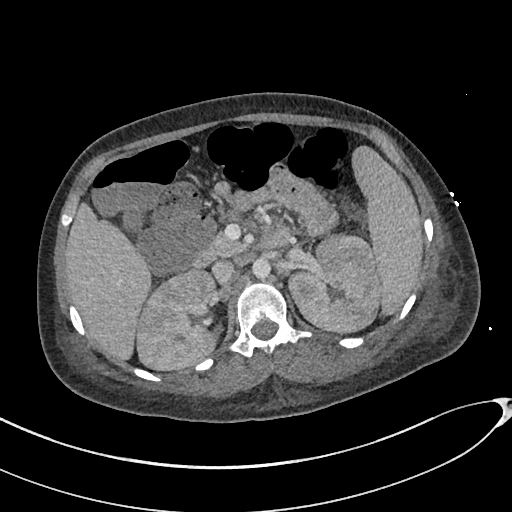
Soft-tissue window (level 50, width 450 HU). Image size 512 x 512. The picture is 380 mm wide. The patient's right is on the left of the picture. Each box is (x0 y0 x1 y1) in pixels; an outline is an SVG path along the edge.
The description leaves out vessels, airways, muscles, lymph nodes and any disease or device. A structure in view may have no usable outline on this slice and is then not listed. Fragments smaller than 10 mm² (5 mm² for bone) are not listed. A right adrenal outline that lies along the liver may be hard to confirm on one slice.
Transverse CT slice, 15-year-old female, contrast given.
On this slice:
Spinal canal at (252 319 276 339). Liver: outline M82 201L98 220L110 222L125 235L149 271L150 286L137 315L133 349L128 359L111 357L90 339L80 312L68 296L66 245Z; 49.0 cm². Spleen at outline M364 145L373 149L401 175L411 192L422 227L419 274L402 307L386 317L380 316V276L368 228V201L356 181L351 164L353 151Z; 39.1 cm². Pancreas at (212 230 242 257); 2.9 cm². The duodenum is at (191 246 217 268); outline M277 225H285L289 229L290 243L287 247L276 250L263 249L251 262L246 265L237 267L234 264L231 260L233 256L254 246L260 240L261 235L266 230Z; 8.0 cm². The small intestine is at outline M277 163H281L294 177L307 180L318 189L338 211L341 217L340 224L324 235L309 240L302 232L296 214L272 199L251 206L253 215L262 226L257 231H248L236 220L227 219L226 214L230 206L214 191L215 184L225 181L230 185L232 194L235 190L255 192L269 183L270 169Z; 23.6 cm². The large intestine is at outline M173 139L185 140L191 149L188 162L176 178L195 185L201 191L205 206L217 226L211 241L192 255L188 268L156 277L137 246L136 236L122 227L123 213L119 211L111 218L99 215L90 202L89 189L98 170L108 162Z; outline M262 121L289 124L299 140L321 125L340 128L349 141L342 185L335 191L322 189L309 179L294 175L280 161L270 167L268 182L257 190L243 191L229 183L206 157V135L223 123L248 125Z; 100.8 cm². Right kidney at outline M194 269L209 273L216 289L207 305L189 313L187 320L193 327H217V343L210 354L195 365L168 371L151 369L141 362L137 353V327L142 309L160 284Z; 33.7 cm². The left kidney is at outline M340 233L366 241L378 276L375 317L366 327L350 333H333L312 323L299 310L288 286L289 278L297 271L320 278L326 275L315 251L323 239Z; 36.1 cm². The bones are at (62 215 71 225); outline M71 307L75 309L80 317L82 327L84 330L82 334L75 328L72 323L70 317Z; (134 369 159 381); (196 359 212 370); outline M254 284H267L277 290L285 302L286 321L295 331V334L309 332L311 335L300 336L293 342L288 340L285 343L276 344L271 351L269 345L255 346L250 356L234 351L231 346L240 332L238 299L248 286Z with a hole M268 318L275 321L279 328L271 339L267 341L259 340L250 332V328L260 320Z; (340 338 362 347); (400 295 415 318); (424 219 432 240). Skin surface: outline M258 92L310 94L358 106L388 122L417 147L453 196L475 253L479 272V307L469 334L446 357L396 381L294 417L201 423L136 415L82 397L67 387L52 370L42 347L38 325L36 285L40 238L50 204L66 173L88 146L116 128L180 106Z.